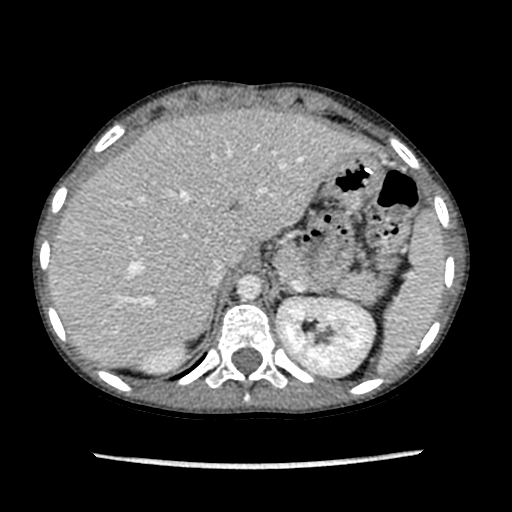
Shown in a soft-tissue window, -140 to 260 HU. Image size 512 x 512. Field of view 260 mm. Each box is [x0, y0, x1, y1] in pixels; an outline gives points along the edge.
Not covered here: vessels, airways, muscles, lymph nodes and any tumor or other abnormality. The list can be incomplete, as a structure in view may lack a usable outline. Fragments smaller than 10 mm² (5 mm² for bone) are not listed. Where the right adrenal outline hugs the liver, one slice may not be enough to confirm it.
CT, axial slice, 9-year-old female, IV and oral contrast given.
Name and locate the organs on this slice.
Liver: outline 252,107 304,116 378,148 349,151 329,167 297,221 253,245 224,276 211,295 205,321 195,333 149,351 125,365 105,366 91,361 77,349 68,335 56,311 48,281 54,237 69,198 92,173 162,120; about 121.0 cm² on this slice
Right kidney: [134, 344, 185, 374]; about 2.6 cm² on this slice
Right adrenal gland: outline 215,294 214,307 209,325 207,339 203,346 186,360 187,355 196,348 206,336 207,332 205,330 195,340 191,340 203,329 207,323
Spinal canal: [231, 348, 261, 372]
Left adrenal gland: [267, 274, 292, 300]
Pancreas: outline 290,242 294,245 295,251 303,265 318,284 327,292 326,294 309,290 304,286 300,279 292,279 285,283 281,282 272,264 272,256 280,247; [335, 269, 378, 307]; about 6.3 cm² on this slice
Left kidney: outline 290,297 344,299 370,314 375,324 373,341 354,370 341,377 320,375 302,367 287,352 276,335 275,315 279,306; about 16.5 cm² on this slice
Small intestine: outline 328,209 339,210 347,215 354,238 354,250 349,266 343,277 330,288 320,282 298,250 300,238 308,223 319,210; about 8.4 cm² on this slice
Stomach: [325, 156, 381, 216]; about 5.9 cm² on this slice
Large intestine: outline 391,168 401,170 414,177 420,191 420,201 409,223 407,238 403,246 394,252 376,252 368,246 366,241 365,214 386,172; about 8.7 cm² on this slice
Spleen: outline 428,206 433,211 443,241 444,278 439,300 427,329 415,345 391,369 376,373 384,348 387,313 412,270 409,246 414,223 418,214; about 14.5 cm² on this slice
Skeleton: [40, 242, 49, 268]; [48, 308, 65, 340]; [52, 188, 66, 212]; [95, 126, 123, 151]; [98, 371, 129, 391]; outline 212,349 215,350 217,353 219,362 189,383 179,383 179,381 183,377 195,369 205,359 209,351; outline 241,305 255,306 265,314 268,331 274,344 270,352 271,360 274,362 276,351 282,349 290,361 311,376 312,381 303,382 275,363 273,364 275,369 287,381 283,387 276,386 264,377 251,380 249,376 261,365 263,357 255,347 242,346 231,353 230,361 244,378 242,380 228,378 216,387 211,387 206,382 206,379 222,363 218,344 222,335 224,317 233,307; [351, 379, 382, 394]; [391, 139, 418, 167]; [417, 322, 439, 353]; [434, 197, 448, 226]; [445, 257, 454, 286]
Outer skin contour: outline 194,80 249,84 300,82 341,92 392,123 443,179 459,208 467,233 467,282 441,344 406,382 375,399 314,413 192,414 155,409 113,397 80,378 60,356 42,322 32,277 34,236 44,203 62,174 112,117 153,92